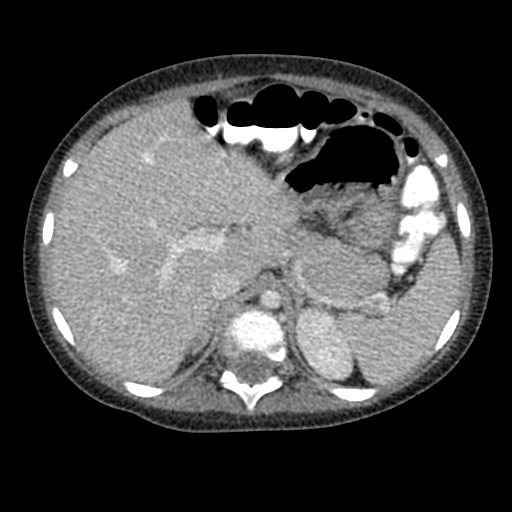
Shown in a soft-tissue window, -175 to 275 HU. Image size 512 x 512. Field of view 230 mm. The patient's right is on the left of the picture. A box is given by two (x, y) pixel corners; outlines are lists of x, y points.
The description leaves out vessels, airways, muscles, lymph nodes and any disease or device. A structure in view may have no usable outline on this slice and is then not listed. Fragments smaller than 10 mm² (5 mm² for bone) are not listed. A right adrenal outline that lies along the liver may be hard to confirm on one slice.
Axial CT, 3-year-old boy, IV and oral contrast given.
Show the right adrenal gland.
Outline (210, 328) (212, 329) (209, 340) (201, 349) (193, 354) (192, 351) (200, 344).
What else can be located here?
- Spinal canal: (235, 353)-(269, 381)
- Liver: outline (179, 100) (187, 102) (192, 122) (206, 138) (246, 162) (289, 198) (296, 211) (296, 221) (288, 231) (279, 257) (262, 267) (202, 320) (175, 370) (162, 379) (143, 383) (102, 372) (82, 355) (76, 345) (58, 305) (52, 280) (55, 215) (64, 190) (101, 138) (136, 116)
- Spleen: outline (443, 231) (452, 239) (458, 258) (454, 307) (430, 356) (416, 371) (393, 383) (371, 383) (358, 365) (343, 318) (382, 317) (390, 312) (414, 281) (435, 238)
- Stomach: outline (356, 123) (369, 124) (386, 132) (397, 143) (403, 158) (405, 171) (395, 195) (391, 242) (386, 250) (371, 249) (342, 239) (320, 212) (302, 212) (276, 183) (285, 169) (308, 154) (332, 128)
- Pancreas: outline (300, 229) (313, 230) (351, 246) (378, 253) (387, 265) (388, 283) (383, 288) (360, 297) (341, 297) (318, 291) (310, 284) (291, 250) (292, 238)
- Large intestine: outline (270, 82) (301, 86) (366, 105) (397, 120) (419, 144) (437, 180) (446, 223) (401, 279) (393, 279) (390, 260) (398, 212) (397, 196) (406, 177) (407, 165) (398, 142) (388, 131) (364, 121) (339, 123) (320, 132) (309, 145) (299, 143) (286, 151) (272, 154) (260, 150) (256, 143) (250, 147) (220, 143) (192, 117) (192, 102) (200, 94) (214, 96) (222, 110) (232, 99) (244, 98)
- Left adrenal gland: (294, 296)-(303, 310)
- Left kidney: outline (307, 307) (317, 308) (327, 313) (339, 323) (345, 332) (353, 360) (352, 372) (345, 379) (332, 380) (320, 375) (310, 366) (301, 351) (296, 335) (296, 324) (301, 310)
- Bones: (42, 213)-(53, 244); (53, 308)-(73, 344); (63, 159)-(77, 176); (125, 382)-(161, 397); (220, 311)-(287, 361); outline (225, 371) (231, 372) (238, 382) (245, 383) (251, 388) (256, 384) (266, 382) (271, 377) (275, 377) (281, 382) (281, 384) (275, 389) (261, 395) (256, 400) (253, 407) (250, 409) (247, 403) (238, 393) (224, 386) (224, 383) (221, 379); (332, 388)-(375, 401); (435, 154)-(447, 166); (435, 310)-(459, 349); (457, 203)-(470, 236)
- Skin surface: outline (254, 53) (316, 56) (369, 68) (412, 90) (440, 116) (467, 155) (485, 198) (492, 242) (487, 304) (471, 344) (455, 366) (428, 389) (381, 413) (316, 429) (223, 433) (169, 429) (94, 399) (65, 375) (47, 350) (32, 320) (24, 287) (23, 243) (28, 210) (38, 179) (55, 148) (74, 124) (112, 90) (142, 74) (171, 64) (209, 56)